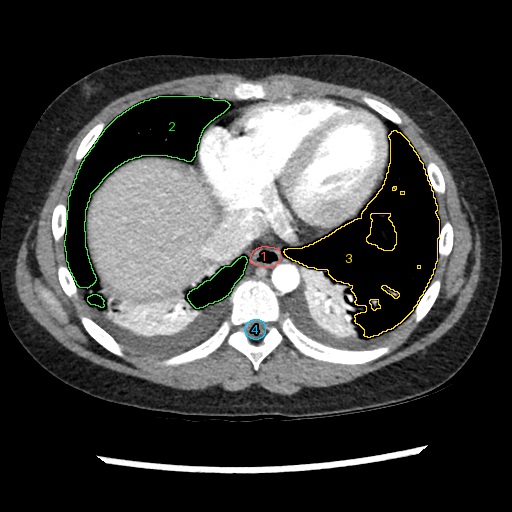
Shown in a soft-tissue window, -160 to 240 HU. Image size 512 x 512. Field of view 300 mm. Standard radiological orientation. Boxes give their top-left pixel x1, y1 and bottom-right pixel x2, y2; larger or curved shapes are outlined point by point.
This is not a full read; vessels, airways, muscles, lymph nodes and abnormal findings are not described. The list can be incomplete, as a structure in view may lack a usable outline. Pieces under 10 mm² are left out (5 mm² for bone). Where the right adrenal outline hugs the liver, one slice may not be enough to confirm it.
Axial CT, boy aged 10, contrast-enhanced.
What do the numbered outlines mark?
1: esophagus
2: right lung
3: left lung
4: spinal canal
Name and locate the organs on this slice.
- Spinal canal: x1=244 y1=319 x2=265 y2=339
- Right lung: outline [158, 96, 199, 96, 225, 100, 230, 105, 203, 129, 191, 161, 166, 155, 135, 157, 116, 167, 90, 194, 85, 210, 85, 246, 96, 280, 87, 288, 79, 287, 68, 267, 64, 246, 68, 196, 78, 169, 98, 137, 117, 116, 144, 100]; x1=87 y1=294 x2=104 y2=307; outline [241, 256, 245, 256, 247, 262, 243, 274, 234, 284, 228, 295, 203, 307, 195, 308, 187, 298, 189, 291, 196, 288, 204, 281, 209, 280, 224, 266, 230, 266]; 37.4 cm²
- Left lung: outline [393, 130, 409, 141, 423, 163, 431, 185, 439, 219, 437, 261, 413, 310, 393, 328, 367, 337, 354, 321, 354, 315, 364, 312, 366, 307, 355, 304, 352, 286, 336, 281, 326, 269, 307, 267, 292, 260, 283, 251, 312, 244, 361, 217, 362, 211, 384, 183, 390, 162, 388, 135] with a hole [372, 213, 390, 214, 388, 219, 396, 233, 396, 243, 391, 250, 384, 250, 366, 240, 370, 234] with a hole [383, 285, 399, 295, 395, 298, 381, 287] with a hole [371, 299, 377, 299, 380, 307, 374, 310, 369, 302]; 46.2 cm²
- Heart: outline [314, 96, 358, 104, 382, 121, 387, 132, 388, 159, 381, 180, 355, 213, 309, 241, 290, 244, 250, 234, 220, 206, 206, 185, 197, 162, 201, 137, 214, 120, 242, 106]; 74.7 cm²
- Esophagus: x1=249 y1=246 x2=280 y2=267; 1.9 cm²
- Liver: outline [145, 157, 176, 159, 198, 169, 221, 213, 200, 252, 204, 258, 218, 265, 179, 293, 133, 304, 105, 294, 88, 250, 86, 216, 92, 196, 105, 179, 124, 164]; 52.9 cm²
- Bones: x1=52 y1=205 x2=65 y2=239; x1=58 y1=267 x2=76 y2=295; outline [100, 124, 102, 125, 102, 128, 99, 134, 83, 156, 78, 159, 76, 157, 76, 154, 82, 140, 92, 129]; outline [83, 318, 91, 320, 106, 332, 117, 344, 120, 354, 109, 350, 98, 342, 85, 328, 82, 321]; outline [225, 323, 228, 327, 225, 336, 220, 344, 208, 354, 185, 362, 167, 363, 169, 360, 188, 352, 207, 341]; outline [272, 328, 275, 328, 277, 330, 281, 336, 281, 339, 279, 343, 260, 361, 257, 369, 254, 367, 252, 361, 244, 353, 231, 345, 229, 342, 229, 339, 232, 334, 236, 332, 242, 332, 250, 345, 258, 347, 264, 344, 264, 339]; x1=232 y1=281 x2=278 y2=324; x1=235 y1=84 x2=263 y2=98; outline [287, 319, 306, 337, 327, 347, 347, 351, 368, 351, 380, 348, 386, 348, 387, 350, 369, 361, 357, 364, 344, 364, 317, 359, 301, 351, 286, 334, 283, 324]; outline [365, 99, 375, 100, 387, 106, 397, 114, 400, 121, 396, 122, 382, 115, 373, 108]; outline [437, 281, 439, 282, 439, 290, 436, 298, 427, 312, 418, 320, 416, 318, 416, 310, 418, 304, 427, 290]; x1=428 y1=163 x2=444 y2=192; x1=439 y1=224 x2=453 y2=254
- Skin surface: outline [162, 54, 209, 58, 308, 54, 360, 56, 409, 74, 434, 91, 454, 111, 471, 136, 493, 187, 501, 230, 501, 268, 495, 300, 483, 333, 468, 359, 449, 380, 411, 401, 343, 415, 307, 419, 277, 415, 202, 417, 150, 411, 99, 399, 58, 379, 25, 349, 12, 329, 1, 298, 0, 240, 1, 214, 26, 144, 54, 100, 84, 76, 123, 60]